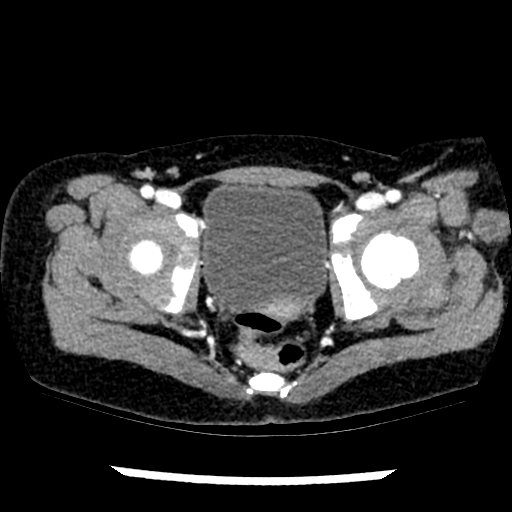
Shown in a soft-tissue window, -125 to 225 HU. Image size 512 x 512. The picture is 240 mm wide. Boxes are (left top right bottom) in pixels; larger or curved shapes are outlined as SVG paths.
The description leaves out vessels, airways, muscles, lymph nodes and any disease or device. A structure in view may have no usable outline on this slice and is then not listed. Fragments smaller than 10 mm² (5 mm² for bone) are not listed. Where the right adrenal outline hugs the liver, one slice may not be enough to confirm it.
Axial CT image, girl, 7 years old, with intravenous contrast.
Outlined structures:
| Structure | Location |
|---|---|
| Head of the right femur | (127 239 162 274) |
| Bladder | outline M226 185L289 189L316 198L325 239V280L318 295L275 298L236 306L211 292L204 265L207 235L204 204L213 190Z |
| Rectum | outline M243 310H260L284 322L285 325L280 333L261 334L256 341L259 345L272 350L285 339L295 340L305 348L306 359L304 364L294 366L281 374L275 371L248 367L238 356L232 354L230 346L239 338V328L232 321V317Z |
| Uterus with cervix | (266 299 305 318) |
| Head of the left femur | (362 234 417 288) |
| Remaining bones | outline M194 263V271L185 294L181 309L177 312L167 311L165 307L175 296L172 288L173 282L171 280L174 269L177 266L184 269H189Z; (176 214 197 237); outline M261 373H272L279 376L283 380L281 386L282 388L290 386L286 395L282 397L280 395V390L278 388L273 391L258 390L252 388V392L248 393L246 391L251 387L249 382L250 379Z; (332 214 361 242); outline M333 254H340L344 258L349 255L356 275L369 292L370 298L377 306L375 311L356 319L346 317L341 287L332 264Z |
| Body surface (skin) | outline M233 134L314 136L379 152H394L421 142L453 137H470L485 147L510 209V302L487 362L470 385L426 401L336 421L214 427L159 421L104 407L53 391L33 377L20 353L1 301L0 216L18 182L35 167L62 156L96 151L135 152Z |